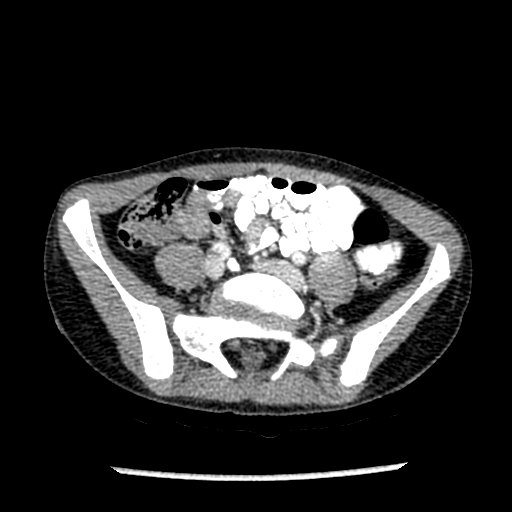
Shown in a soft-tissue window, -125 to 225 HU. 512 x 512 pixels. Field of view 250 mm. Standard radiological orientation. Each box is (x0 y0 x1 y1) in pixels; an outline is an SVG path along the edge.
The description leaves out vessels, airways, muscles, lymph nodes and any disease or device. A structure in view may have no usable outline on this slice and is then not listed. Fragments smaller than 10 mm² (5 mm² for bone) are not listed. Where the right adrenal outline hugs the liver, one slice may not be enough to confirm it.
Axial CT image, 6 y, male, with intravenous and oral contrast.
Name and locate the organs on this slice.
- Large intestine: outline M170 176L187 177L195 191L214 201L218 233L200 239L168 241L142 250L124 248L117 237L122 212L139 195Z; outline M390 269H395L396 273L378 287L372 289L367 288L360 281V277L363 274H376Z
- Small intestine: outline M254 174L334 180L344 184L371 203L391 223L400 238L398 255L383 269L370 271L346 250L308 253L298 249L284 257L270 249L254 254L237 271H230L226 264L234 254V241L220 210L219 197L200 190L196 182L203 178Z
- Bones: outline M81 199L88 202L93 232L101 256L117 281L138 301L159 308L163 316L173 358L172 371L165 378L157 379L146 373L141 342L128 308L106 273L81 248L63 220L66 211Z; outline M178 314L205 318H231L235 321L249 322L265 332L271 330L288 332L290 339L235 336L223 340L219 344V350L235 373L234 377H230L212 363L192 355L181 345L180 339L173 329Z; outline M250 273L267 274L281 280L291 288L301 301L303 312L298 317L293 318L285 314L266 311L257 304L226 298L224 294L225 283L233 278Z; outline M296 340L302 341L313 350V359L308 365L305 366L290 361L283 371L275 379H272V376L279 370L280 366L283 363L292 343Z; (321 339 336 355); outline M438 244L443 246L447 253L449 276L420 296L397 320L378 344L365 377L358 383L349 386L342 383L340 379L342 375L341 366L347 358L354 337L358 332L394 313L412 296L424 280Z
- Skin surface: outline M215 147L289 149L327 156L399 184L449 213L463 230L469 244L472 284L460 327L443 354L408 385L377 401L345 411L299 417H242L171 407L129 393L92 369L58 329L44 284L46 233L59 197L70 185L90 176Z